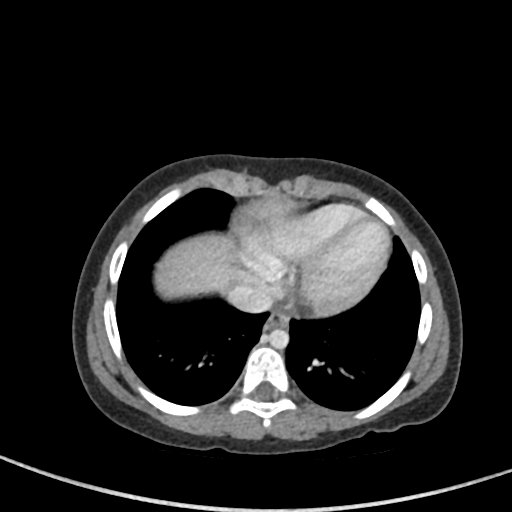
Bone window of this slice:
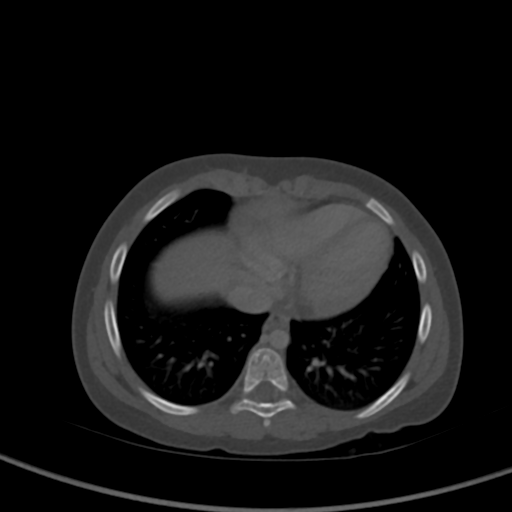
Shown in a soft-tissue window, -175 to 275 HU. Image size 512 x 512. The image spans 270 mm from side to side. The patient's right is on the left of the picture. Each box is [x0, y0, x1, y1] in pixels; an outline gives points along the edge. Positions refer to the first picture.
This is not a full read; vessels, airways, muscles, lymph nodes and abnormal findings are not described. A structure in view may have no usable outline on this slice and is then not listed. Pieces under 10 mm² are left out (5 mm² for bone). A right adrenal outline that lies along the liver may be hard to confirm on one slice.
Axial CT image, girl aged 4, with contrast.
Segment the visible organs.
Spinal canal: [255, 382, 273, 401]
Right lung: outline 204,188 230,197 232,205 226,221 222,225 196,229 168,243 149,265 149,293 159,306 165,308 187,310 224,304 244,314 264,314 266,317 258,339 247,352 231,386 216,399 185,405 152,390 130,364 118,328 118,286 128,251 144,227 175,202 with a hole 207,349 217,356 209,359 214,362 209,376 204,368 199,370 195,366
Left lung: outline 395,237 409,256 419,290 419,322 411,355 393,384 367,405 349,410 322,405 304,393 286,367 290,323 292,320 330,318 357,305 388,267 with a hole 315,357 324,364 308,371 307,367
Heart: outline 329,204 350,205 382,220 391,235 390,255 375,283 357,303 325,317 298,317 287,311 269,292 245,285 240,280 238,249 230,233 233,215 240,211 259,221 282,221 304,216
Esophagus: [264, 313, 288, 330]
Liver: outline 211,230 225,233 235,246 237,285 216,298 163,302 155,293 151,280 158,258 178,240; outline 267,195 276,195 289,199 295,206 295,214 290,217 280,219 258,219 243,211 242,208 247,202 252,199
Bones: outline 109,300 112,302 113,305 115,322 119,336 119,356 116,355 112,348 104,322 104,306 106,302; outline 123,243 126,245 125,257 116,281 112,282 109,273 110,263 114,252; outline 139,388 142,388 155,396 173,404 193,407 198,410 195,413 188,415 174,415 167,413 148,401 141,393; outline 173,190 179,191 178,196 153,217 144,221 144,216 148,210 160,198; outline 243,398 247,398 255,402 271,403 275,403 283,399 288,399 295,407 292,409 283,409 277,412 268,419 270,422 269,425 265,426 265,419 252,411 244,409 236,413 232,413 232,406; outline 259,348 269,348 277,353 281,358 287,381 287,388 284,391 278,389 267,379 263,379 252,390 244,393 244,378 248,361 252,353; outline 407,373 409,373 409,376 405,385 401,391 387,405 367,417 356,417 360,412 368,408 387,392; [366, 198, 394, 224]; [412, 251, 426, 282]; outline 425,304 428,304 431,308 432,318 429,333 425,340 421,342 419,340 418,330 422,309
Skin surface: outline 213,154 308,157 348,164 386,181 416,208 447,255 461,309 462,353 457,382 449,401 437,415 422,423 373,433 323,450 242,455 183,449 151,441 118,425 95,405 78,373 72,343 74,300 88,252 113,210 145,177 173,162